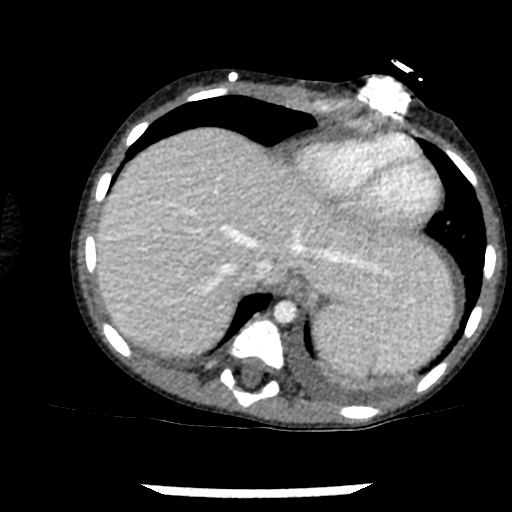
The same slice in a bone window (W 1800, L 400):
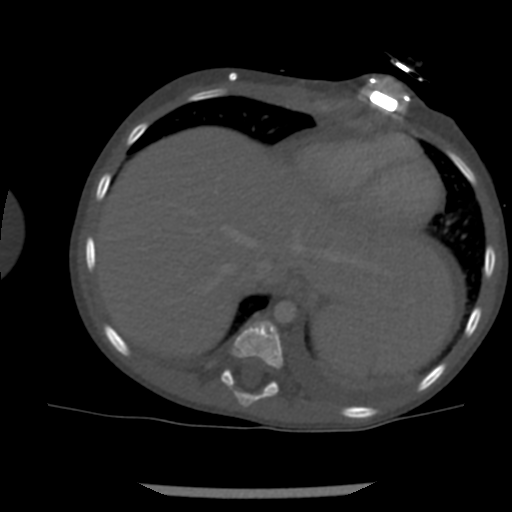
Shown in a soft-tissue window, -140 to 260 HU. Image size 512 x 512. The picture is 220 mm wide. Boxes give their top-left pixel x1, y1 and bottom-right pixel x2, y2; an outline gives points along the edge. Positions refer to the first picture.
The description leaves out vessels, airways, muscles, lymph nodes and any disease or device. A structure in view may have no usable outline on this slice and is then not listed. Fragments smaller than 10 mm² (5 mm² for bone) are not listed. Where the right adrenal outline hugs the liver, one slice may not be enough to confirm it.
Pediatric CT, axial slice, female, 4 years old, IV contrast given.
Anatomy:
[{"structure": "liver", "location": ["outline [208, 127, 229, 130, 277, 154, 301, 176, 328, 214, 341, 224, 367, 232, 417, 238, 442, 255, 454, 281, 455, 311, 445, 340, 426, 362, 400, 375, 375, 374, 372, 370, 378, 355, 378, 337, 367, 313, 353, 303, 321, 293, 296, 271, 289, 272, 280, 283, 255, 286, 244, 292, 218, 341, 193, 359, 159, 357, 136, 347, 118, 332, 104, 308, 97, 285, 97, 230, 104, 205, 118, 177, 136, 156, 166, 138]"]},
{"structure": "right lung", "location": ["outline [224, 96, 243, 96, 301, 112, 309, 115, 314, 125, 295, 131, 274, 143, 264, 143, 223, 125, 196, 125, 164, 135, 134, 153, 128, 153, 146, 130, 166, 114, 191, 102]", "outline [250, 296, 266, 296, 268, 299, 267, 304, 261, 309, 258, 309, 253, 312, 243, 322, 234, 327, 234, 320, 238, 312, 240, 303]"]},
{"structure": "spinal canal", "location": ["x1=233 y1=361 x2=268 y2=391"]},
{"structure": "esophagus", "location": ["x1=278 y1=273 x2=308 y2=298"]},
{"structure": "heart", "location": ["outline [394, 131, 407, 135, 419, 148, 441, 188, 438, 204, 422, 225, 410, 232, 371, 231, 339, 221, 325, 208, 290, 161, 292, 153, 309, 141]"]},
{"structure": "spleen", "location": ["outline [332, 302, 356, 306, 366, 314, 373, 328, 377, 344, 376, 356, 364, 379, 350, 379, 336, 373, 326, 365, 316, 347, 312, 331, 314, 316, 320, 306]"]},
{"structure": "left lung", "location": ["outline [424, 143, 435, 147, 451, 161, 469, 183, 479, 206, 484, 237, 483, 263, 480, 269, 479, 289, 473, 298, 468, 296, 466, 273, 452, 250, 442, 241, 442, 237, 457, 218, 450, 213, 439, 218, 439, 225, 434, 220, 437, 215, 444, 213, 447, 192, 436, 166, 424, 150]"]},
{"structure": "skeleton", "location": ["x1=85 y1=236 x2=96 y2=271", "x1=95 y1=173 x2=110 y2=200", "x1=104 y1=325 x2=129 y2=355", "x1=126 y1=122 x2=147 y2=145", "x1=188 y1=88 x2=225 y2=100", "x1=220 y1=369 x2=234 y2=389", "x1=232 y1=320 x2=282 y2=368", "x1=233 y1=381 x2=278 y2=406", "x1=341 y1=406 x2=377 y2=418", "x1=417 y1=363 x2=446 y2=391", "outline [448, 150, 457, 155, 472, 171, 476, 180, 475, 184, 472, 183, 457, 166, 447, 153]", "x1=465 y1=307 x2=481 y2=336", "x1=484 y1=246 x2=496 y2=278"]},
{"structure": "outer skin contour", "location": ["outline [217, 69, 324, 81, 367, 75, 391, 76, 450, 120, 481, 162, 510, 244, 509, 281, 487, 331, 468, 359, 441, 389, 406, 413, 380, 425, 358, 430, 290, 431, 201, 411, 172, 401, 128, 375, 103, 352, 86, 327, 72, 286, 70, 246, 82, 193, 94, 166, 121, 126, 151, 96, 180, 78]"]}]